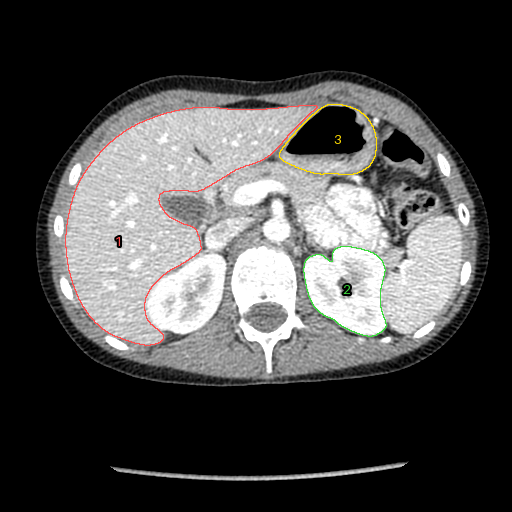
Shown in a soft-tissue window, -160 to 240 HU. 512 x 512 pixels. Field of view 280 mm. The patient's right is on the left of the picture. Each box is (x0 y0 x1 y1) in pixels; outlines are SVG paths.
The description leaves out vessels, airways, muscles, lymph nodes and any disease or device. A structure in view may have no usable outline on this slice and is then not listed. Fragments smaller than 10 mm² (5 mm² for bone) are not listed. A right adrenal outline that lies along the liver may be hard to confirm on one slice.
Axial CT image, male, 12 years old, IV and oral contrast given.
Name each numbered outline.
1: liver
2: left kidney
3: stomach
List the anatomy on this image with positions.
Liver: outline M298 105L317 107L264 159L236 169L204 189L170 190L159 195V203L170 217L196 229L201 246L198 253L164 274L145 298L146 317L163 334V339L150 345L134 343L108 333L95 323L82 306L72 284L65 234L76 186L99 152L131 126L174 110L192 107L265 109Z
Right kidney: outline M210 254L221 256L226 266L221 297L212 316L199 328L186 333H177L156 326L147 310L148 298L154 287L170 273Z
Gallbladder: outline M168 193H185L197 196L209 204L211 207L210 214L197 223H189L177 219L165 209L161 202L162 196Z
Duodenum: (203 187 217 203)
Pancreas: outline M265 162H278L308 174L327 176L329 180L323 198L298 211L292 205L290 194L283 183L274 179H261L243 183L234 191L233 201L243 207L229 205L222 199L220 188L228 176Z; (384 247 403 269)
Vertebral canal: outline M262 304H274L280 307L284 314V318L281 324L270 331H262L257 329L250 323L248 319L250 311L254 307Z
Stomach: outline M327 104L355 108L373 126L376 137L375 156L362 171L353 174L313 173L295 167L279 157L280 150L295 131Z
Small bowel: outline M337 183H353L370 188L381 223L391 238L390 245L383 253L345 243L323 250L311 243L297 215L313 204L321 203L331 186Z
Left kidney: outline M340 246L368 250L383 262L385 271L380 289V306L386 326L376 335H362L341 326L320 313L308 296L303 272L305 260L309 256L321 254L331 261L333 250Z
Large bowel: outline M384 122H389L396 126L415 140L425 150L430 159V168L426 174L424 175L409 169L396 167L384 159L379 147V132Z; outline M403 185L419 191L426 190L435 194L442 202L441 210L423 218L409 229H403L394 217L390 208L391 193L396 188Z
Spleen: outline M437 215L452 216L460 227L462 251L457 281L449 299L435 315L414 331L401 333L394 330L386 319L382 300L384 283L390 274L400 273L406 268V245L411 232L424 220Z
Bone: (54 216 63 236); (60 277 72 299); (69 164 81 184); (105 336 127 349); outline M260 246L281 251L289 258L296 284L294 314L304 326H294L288 337L279 339L274 344L269 372L261 344L246 339L239 324L243 319L254 329L269 333L286 320L287 311L276 302L261 301L240 313L231 287L233 269L239 255L247 249Z; (414 321 434 337); (437 154 449 175); (458 204 469 224); (460 262 471 284)
Body surface (skin): outline M326 70L370 76L402 92L430 118L469 169L485 206L489 254L479 293L459 328L436 351L408 367L380 375L332 381L225 387L162 383L120 373L89 357L67 334L50 307L42 289L36 260V223L44 190L55 166L84 127L122 92L162 76L189 74L275 80Z